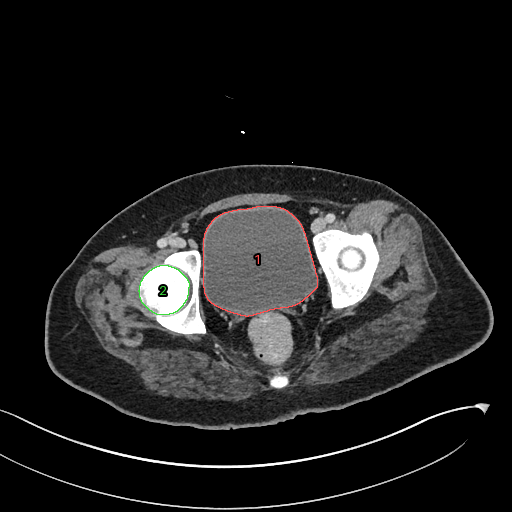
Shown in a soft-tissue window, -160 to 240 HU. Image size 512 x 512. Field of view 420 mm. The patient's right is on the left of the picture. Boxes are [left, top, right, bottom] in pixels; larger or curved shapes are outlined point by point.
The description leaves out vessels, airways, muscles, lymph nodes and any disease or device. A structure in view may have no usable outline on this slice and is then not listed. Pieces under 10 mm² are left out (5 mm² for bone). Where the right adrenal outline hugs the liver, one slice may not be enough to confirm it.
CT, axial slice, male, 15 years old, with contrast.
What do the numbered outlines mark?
1: urinary bladder
2: right femoral head
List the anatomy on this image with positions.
Right femoral head at outline 159,265 168,265 178,269 189,282 187,299 177,311 169,314 156,314 152,312 141,302 139,297 138,290 143,276 149,270; about 13.5 cm² on this slice. Urinary bladder at outline 256,206 283,208 299,221 315,268 317,287 295,305 245,316 222,309 207,299 203,287 203,238 206,228 218,215; about 70.0 cm² on this slice. Rectum: outline 271,311 279,312 288,319 293,341 293,348 290,355 279,365 266,363 256,357 253,352 252,342 248,336 248,327 251,319 254,316; about 13.2 cm² on this slice. The left femoral head is at outline 347,249 354,249 361,254 362,259 358,267 348,268 342,265 340,261 340,256 342,252; about 2.5 cm² on this slice. Other bones at outline 192,250 197,251 200,256 198,309 205,327 205,332 186,334 168,329 163,326 156,317 158,315 169,315 181,311 189,303 193,289 190,277 182,269 180,270 174,266 166,264 164,261 173,253; [272, 377, 287, 387]; outline 331,229 352,235 369,234 379,257 369,287 364,295 355,303 340,308 335,308 332,305 330,285 313,242 313,238 317,234 with a hole 348,245 360,248 366,256 364,266 357,271 348,272 337,266 336,259 339,251. The outer skin contour is at outline 248,164 286,164 332,170 379,182 406,198 435,224 484,291 493,314 487,338 463,357 370,399 341,409 305,413 260,427 199,429 155,423 123,413 62,380 46,358 46,309 57,279 87,241 116,214 170,182 207,170.